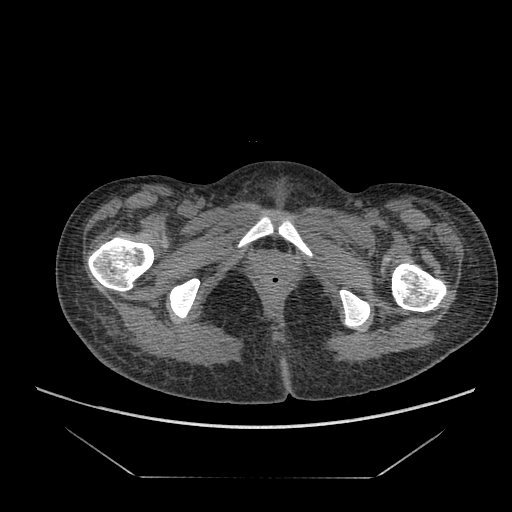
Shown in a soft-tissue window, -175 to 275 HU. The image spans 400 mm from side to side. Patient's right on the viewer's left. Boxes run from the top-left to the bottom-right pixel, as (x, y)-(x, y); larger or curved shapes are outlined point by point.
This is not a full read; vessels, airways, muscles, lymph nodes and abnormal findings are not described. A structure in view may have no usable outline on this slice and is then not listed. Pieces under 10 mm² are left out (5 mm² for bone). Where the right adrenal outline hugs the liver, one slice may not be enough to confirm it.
Pediatric CT, axial slice, girl, 15 years old.
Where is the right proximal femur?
At (88, 237)-(153, 290); 15.0 cm².
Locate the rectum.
At (257, 269)-(291, 319); 7.7 cm².
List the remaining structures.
Left proximal femur: (392, 263)-(446, 311); 11.7 cm²
Other bones: (170, 278)-(199, 317); outline (263, 218) (267, 218) (269, 220) (272, 227) (272, 231) (270, 233) (257, 237) (243, 245) (240, 245) (239, 243) (243, 237); outline (285, 222) (288, 222) (292, 225) (301, 240) (309, 249) (311, 253) (310, 255) (305, 253) (280, 233) (279, 228); (340, 290)-(369, 326)
Skin surface: outline (264, 161) (287, 161) (309, 166) (351, 192) (379, 184) (416, 184) (442, 190) (461, 200) (481, 223) (495, 260) (497, 296) (486, 325) (445, 359) (411, 379) (361, 395) (322, 401) (295, 397) (256, 405) (197, 401) (155, 391) (105, 366) (76, 334) (58, 298) (58, 245) (76, 207) (94, 190) (124, 178) (165, 176) (192, 184) (208, 184) (243, 166)